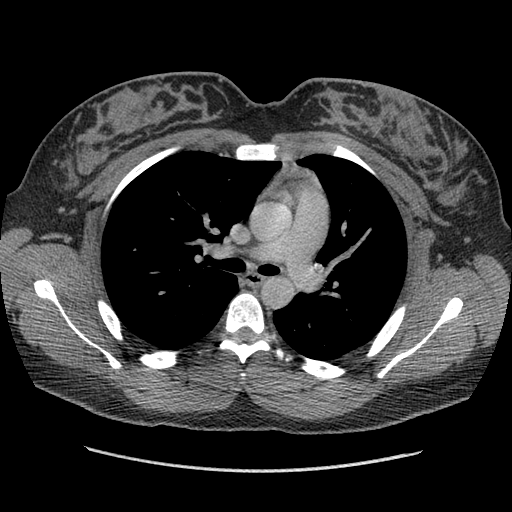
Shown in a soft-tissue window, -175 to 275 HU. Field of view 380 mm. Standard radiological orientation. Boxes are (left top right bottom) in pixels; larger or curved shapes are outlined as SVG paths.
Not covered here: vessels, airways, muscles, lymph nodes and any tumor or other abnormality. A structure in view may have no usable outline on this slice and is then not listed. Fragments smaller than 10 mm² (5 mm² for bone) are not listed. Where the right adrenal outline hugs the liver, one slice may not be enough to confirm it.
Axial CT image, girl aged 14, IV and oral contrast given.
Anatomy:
| Organ or tissue | Where |
|---|---|
| Right breast | outline M172 75H208L223 79L245 98V114L226 125H198L164 131L122 150L107 160L58 213H39L26 204L22 194L26 174L47 139L65 118L107 90L137 80Z |
| Right lung | outline M181 152H208L221 158L253 162L255 198L247 214L233 223L220 240L196 237L182 242L186 246L200 248L193 257L197 264L204 262L206 257L225 260L228 272L237 280V290L204 335L182 347L164 349L131 331L116 312L102 272V238L112 207L122 191L153 165Z with a hole M184 199L198 211L210 212V223L220 229L219 236L207 233L201 217Z with a hole M160 289L166 290L162 296L156 294Z |
| Spinal canal | (238 327 254 341) |
| Esophagus | (244 273 264 287) |
| Left lung | outline M313 154L348 160L367 171L391 198L405 233V274L387 318L369 340L331 359H315L298 352L279 333L274 323V313L287 306L297 294L316 293L319 297L330 296L340 300L342 296L336 290L340 283L334 279L327 285L328 277L335 266L352 256L372 231L370 226L353 244L325 264L317 260L330 234L332 208L315 171L299 162Z with a hole M345 219L348 227L343 237L339 226Z |
| Thymus | outline M288 159L299 164L308 173V175L290 179L284 182L282 180L283 169Z |
| Left breast | outline M313 81L348 82L405 92L449 117L475 140L491 165L498 192L494 214L474 222H457L443 217L434 209L414 177L373 147L342 133L288 125L283 117L287 100L300 87Z |
| Skeleton | outline M42 279H45L50 282L51 286L54 289V293L58 303L73 326L88 340L98 347L91 345L75 332L68 324L60 309L55 303L50 299L40 297L36 293L34 283Z; outline M101 301L108 306L115 314L119 322V332L121 335L120 339L116 338L105 324L100 314L98 306L99 302Z; (101 349 119 368); outline M172 148L176 149L135 176L110 201L119 183L137 165L160 152Z; (141 351 175 368); outline M224 340L233 341L238 345H251L260 340H263L268 345L269 348L266 350H256L242 362L235 352L228 348L220 347V344Z; (226 294 264 334); (236 144 275 159); (277 350 282 356); (303 359 343 378); outline M337 146H341L355 154L372 170V172L355 161L335 155L334 152Z; outline M400 308H403L404 312L398 328L387 343L377 353L369 356L368 353L378 334L388 320Z; outline M454 297L459 298L462 302V306L458 314L454 318L442 323L417 349L399 360L382 377H379L378 374L394 357L402 352L411 349L433 329L448 302Z |
| Outer skin contour | outline M188 71L219 74L249 98L261 103L278 100L313 78H347L384 84L434 104L474 136L486 153L499 184L503 213L510 226L511 271L510 294L499 333L487 363L467 397L439 411L376 431L295 435L283 431H200L182 427L127 425L99 417L44 391L35 383L18 349L1 294V218L6 202L43 138L77 105L106 88L134 78Z |